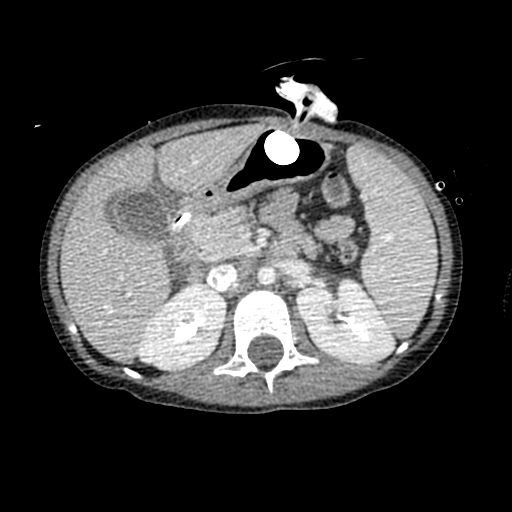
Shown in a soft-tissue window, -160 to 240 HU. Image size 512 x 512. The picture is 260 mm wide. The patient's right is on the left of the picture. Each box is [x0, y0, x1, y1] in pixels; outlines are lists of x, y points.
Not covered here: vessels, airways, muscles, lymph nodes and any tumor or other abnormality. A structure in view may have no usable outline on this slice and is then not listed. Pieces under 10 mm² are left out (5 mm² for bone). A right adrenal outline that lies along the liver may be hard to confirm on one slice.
CT, axial slice, 5 y, girl, contrast-enhanced.
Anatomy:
Spinal canal: [250, 336, 281, 367]
Liver: outline 146,146 153,149 152,178 143,185 113,191 107,198 104,211 106,222 119,236 158,245 163,251 168,273 168,294 143,320 137,333 136,357 127,363 95,348 78,326 62,284 61,248 70,213 88,182 105,166; outline 251,124 260,124 257,133 220,173 205,184 189,191 178,191 160,179 157,162 158,151 163,144 199,133
Gallbladder: outline 150,186 164,189 172,199 166,222 166,234 162,240 123,233 114,227 107,217 110,201 117,193
Spleen: outline 355,144 373,148 398,164 417,188 431,219 437,249 435,278 423,315 414,332 405,339 396,335 362,277 361,267 371,243 371,231 347,161 348,148
Stomach: outline 293,124 299,125 324,144 328,153 324,170 310,177 267,185 246,194 224,194 223,183 227,174 258,135 266,129
Pancreas: [191, 207, 251, 259]
Duodenum: outline 207,185 214,186 219,193 220,198 213,203 198,219 185,228 180,230 171,226 171,220 184,202 200,188
Small intestine: outline 283,188 291,188 297,194 295,217 309,232 317,246 319,256 315,259 301,255 283,256 278,254 276,246 280,231 271,225 263,223 258,218 258,213 264,200 272,192; [315, 215, 355, 241]
Large intestine: [321, 171, 349, 207]; [340, 238, 357, 262]
Right kidney: outline 200,282 216,290 226,303 223,328 215,347 205,359 182,370 165,371 151,366 140,354 140,340 145,325 173,295 186,286
Left kidney: outline 342,278 351,278 363,289 395,339 395,348 383,359 371,363 353,363 326,353 313,342 297,306 296,293 312,280 335,284
Skeleton: [125, 368, 139, 377]; outline 254,292 269,292 283,301 288,313 292,336 295,338 293,341 295,349 302,356 317,360 313,363 297,364 289,370 283,369 275,373 271,390 265,376 277,366 284,355 284,349 276,336 263,331 250,340 246,350 248,358 256,368 255,371 249,371 243,376 214,373 214,370 225,365 236,351 235,311 239,302; [396, 344, 405, 354]
Outer skin contour: outline 207,104 267,104 287,112 296,124 314,117 328,122 359,122 404,146 429,169 453,207 461,236 463,265 453,318 437,348 416,371 390,387 336,407 268,413 214,413 160,405 105,387 87,377 72,362 52,328 40,288 40,248 58,195 87,160 116,140 173,112